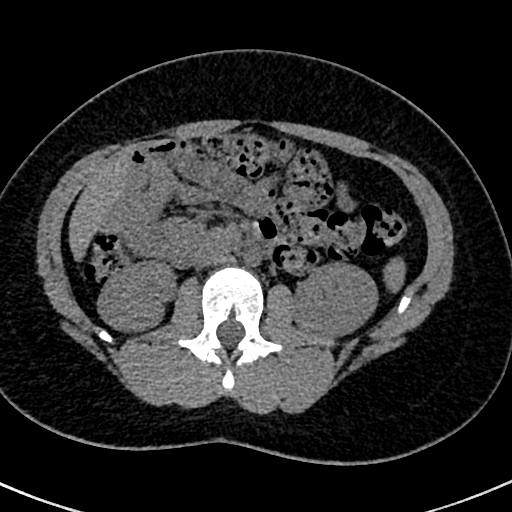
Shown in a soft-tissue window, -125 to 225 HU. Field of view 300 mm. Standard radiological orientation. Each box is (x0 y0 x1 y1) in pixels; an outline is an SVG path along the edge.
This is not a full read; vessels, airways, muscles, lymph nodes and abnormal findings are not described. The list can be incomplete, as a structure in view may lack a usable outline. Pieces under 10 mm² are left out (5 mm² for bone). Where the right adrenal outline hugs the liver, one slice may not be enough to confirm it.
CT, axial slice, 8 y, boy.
Anatomy:
- Liver: outline M122 150H127L122 186L95 228L81 256L76 259L69 238L70 221L74 208L98 169L109 158Z; about 9.9 cm² on this slice
- Large intestine: (82 233 133 283); outline M225 133H255L273 139L286 135L298 145L316 148L327 161L335 187V196L327 206L329 209H340L355 216L361 204L372 200L396 211L407 225L406 234L373 258L335 259L328 257L320 248L319 263L303 277H294L277 269L268 261L266 251L274 242L286 237L275 225L271 213L282 188L284 170L276 161L269 159L259 178L251 180L238 175L209 155L200 140L204 136Z; about 49.6 cm² on this slice
- Right kidney: outline M147 260H158L169 265L177 283L176 296L174 300L165 302L163 318L154 327L135 332L120 331L107 323L98 313L96 309L98 295L113 274Z; about 15.0 cm² on this slice
- Small intestine: outline M155 139L195 142L207 156L250 182L278 170L281 173L279 188L268 213L281 236L264 249L254 243L231 251L208 247L179 249L167 258L141 256L128 250L115 232L102 229L100 225L124 188L130 146Z; outline M340 177L346 180L349 191L354 196L359 198V202L352 212H349L340 206H336L335 204V201L338 197L336 182Z; about 53.4 cm² on this slice
- Duodenum: (171 251 191 268); about 1.1 cm² on this slice
- Spinal canal: (216 320 245 346)
- Left kidney: outline M329 263H345L365 270L373 278L378 293L377 305L371 316L358 328L339 336H326L304 329L297 324L294 316L296 288L319 267Z; about 16.9 cm² on this slice
- Spleen: (382 256 405 293); about 2.3 cm² on this slice
- Skeleton: (100 331 110 341); outline M226 268L243 270L258 282L262 295L258 331L265 341L281 346L279 350L239 364L243 351L238 345L245 336V328L236 319L233 306L215 330L220 346L212 349L219 363L202 360L188 347L179 343L180 340H192L201 333L204 325V286L214 274Z; (222 371 233 388); (399 297 409 311)
- Outer skin contour: outline M239 48L281 50L322 58L356 70L396 91L426 113L453 140L478 174L493 203L510 240V367L490 399L468 423L426 449L391 461L364 465L310 463L226 443L145 451L111 449L81 443L49 431L1 398V186L62 120L108 86L161 62L201 52Z